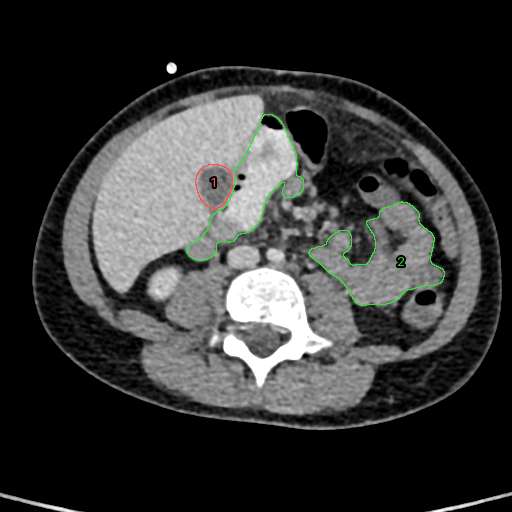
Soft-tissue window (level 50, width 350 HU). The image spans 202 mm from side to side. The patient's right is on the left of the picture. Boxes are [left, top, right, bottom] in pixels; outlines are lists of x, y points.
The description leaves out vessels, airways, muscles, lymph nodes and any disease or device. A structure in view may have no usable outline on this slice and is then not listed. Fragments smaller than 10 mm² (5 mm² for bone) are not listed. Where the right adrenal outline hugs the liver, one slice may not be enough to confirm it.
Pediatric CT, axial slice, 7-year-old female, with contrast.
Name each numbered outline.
1: gallbladder
2: small intestine
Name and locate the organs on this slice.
The liver is at outline 241,95 256,95 263,104 243,153 234,164 205,163 193,177 196,195 208,213 205,228 189,243 149,260 125,290 116,290 100,266 93,238 94,209 108,170 135,139 158,123 195,106; 26.6 cm². Gallbladder: [195, 164, 232, 208]; 2.1 cm². Small intestine at outline 264,114 276,116 283,124 296,154 296,174 303,179 303,189 293,197 284,197 282,182 267,197 255,227 239,234 233,241 219,241 211,257 194,259 188,255 186,248 203,234 213,213 228,201 234,186 235,168 246,153; outline 401,201 418,211 419,222 432,233 434,241 430,260 443,269 443,279 434,285 408,289 390,303 360,305 344,284 308,252 325,244 335,232 348,230 351,246 343,255 353,265 365,264 375,247 374,236 366,221 376,218 382,208; 22.0 cm². Large intestine at [283, 105, 330, 172]; [356, 172, 400, 207]; outline 393,155 402,156 427,171 443,195 457,234 458,253 454,259 449,259 442,250 439,243 440,232 428,217 424,206 383,172 380,166 381,160; [401, 287, 442, 328]; 11.5 cm². Right kidney at [148, 267, 181, 299]; 1.3 cm². Bones: outline 264,268 281,272 293,280 303,299 308,327 329,344 313,352 306,350 297,359 277,362 268,370 261,385 258,385 246,361 227,353 223,345 225,338 232,335 243,342 254,356 263,359 291,339 292,332 287,327 269,321 239,321 227,309 227,295 233,281 247,272. Skin surface at outline 214,66 261,66 321,72 372,86 400,102 422,120 471,175 489,207 499,240 501,307 495,334 483,360 456,391 414,413 363,427 296,429 226,421 180,413 127,395 87,373 52,340 34,301 32,260 44,212 64,170 88,139 129,102 173,78.